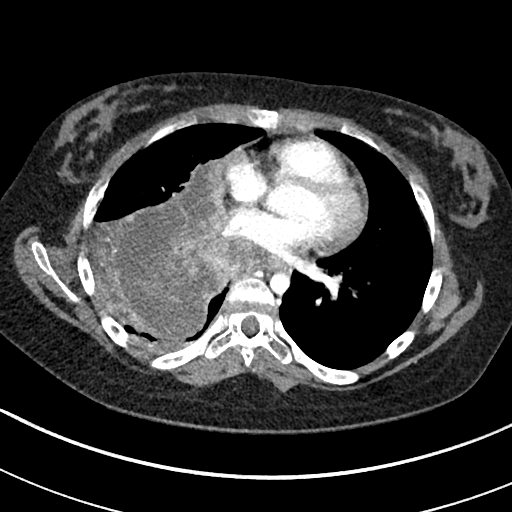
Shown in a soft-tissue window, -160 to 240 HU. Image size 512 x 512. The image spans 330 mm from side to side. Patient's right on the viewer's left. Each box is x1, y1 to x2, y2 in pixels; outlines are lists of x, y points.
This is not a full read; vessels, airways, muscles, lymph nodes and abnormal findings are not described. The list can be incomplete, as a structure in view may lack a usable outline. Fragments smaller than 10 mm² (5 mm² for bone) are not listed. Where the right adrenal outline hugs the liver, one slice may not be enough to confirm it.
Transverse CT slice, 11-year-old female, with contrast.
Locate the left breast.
Outline [385, 101, 413, 104, 436, 114, 467, 132, 489, 152, 509, 194, 507, 219, 499, 233, 489, 239, 468, 240, 448, 231, 427, 171, 364, 121, 368, 110]; 41.7 cm².
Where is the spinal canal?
Outline [248, 317, 256, 319, 258, 323, 257, 330, 253, 334, 247, 334, 242, 329, 242, 323].
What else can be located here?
Right breast: outline [178, 76, 216, 84, 223, 90, 223, 95, 169, 115, 132, 135, 105, 159, 84, 189, 62, 191, 47, 180, 41, 164, 44, 142, 56, 121, 69, 108, 119, 84]; 40.1 cm²
Right lung: outline [201, 124, 235, 124, 258, 128, 262, 133, 239, 143, 219, 157, 199, 161, 187, 178, 179, 181, 178, 189, 162, 201, 139, 207, 114, 219, 99, 221, 96, 218, 110, 181, 134, 156, 178, 130]; x1=208 y1=295 x2=223 y2=317; 28.2 cm²
Heart: outline [284, 133, 308, 134, 327, 142, 350, 161, 363, 180, 367, 194, 363, 227, 348, 244, 333, 253, 313, 258, 278, 255, 242, 235, 226, 217, 222, 191, 225, 158, 246, 143]; 60.9 cm²
Esophagus: x1=266 y1=255 x2=279 y2=268
Left lung: outline [321, 131, 334, 131, 361, 141, 383, 155, 398, 170, 411, 189, 432, 251, 431, 271, 421, 304, 409, 325, 378, 356, 351, 369, 329, 367, 307, 355, 280, 319, 282, 298, 294, 272, 322, 284, 332, 300, 338, 297, 342, 274, 329, 274, 318, 261, 350, 245, 360, 235, 368, 219, 369, 196, 362, 174, 344, 152, 318, 135]; 77.2 cm²
Bones: outline [35, 242, 43, 247, 49, 265, 57, 278, 77, 298, 77, 300, 75, 301, 71, 299, 54, 277, 46, 272, 40, 266, 32, 250, 32, 244]; outline [80, 258, 83, 260, 87, 260, 92, 272, 94, 287, 91, 294, 84, 289, 79, 276, 78, 260]; outline [102, 175, 107, 176, 107, 184, 101, 197, 95, 203, 96, 209, 91, 219, 88, 223, 84, 225, 83, 214, 86, 201, 97, 180]; outline [105, 317, 110, 317, 118, 323, 127, 334, 124, 346, 116, 343, 104, 329, 102, 325, 102, 320]; x1=150 y1=126 x2=173 y2=141; outline [251, 311, 269, 316, 274, 323, 280, 322, 298, 348, 316, 363, 334, 370, 352, 372, 357, 378, 343, 384, 325, 381, 298, 361, 293, 352, 290, 355, 291, 360, 283, 363, 261, 345, 251, 348, 253, 357, 248, 365, 241, 354, 244, 347, 239, 344, 227, 347, 212, 358, 206, 357, 204, 352, 200, 353, 173, 368, 163, 369, 152, 364, 157, 358, 183, 349, 198, 340, 220, 316, 228, 319, 232, 314] with a hole [247, 315, 254, 315, 260, 326, 259, 331, 251, 338, 247, 338, 241, 331, 241, 321] with a hole [274, 329, 289, 342, 291, 349, 276, 337]; outline [249, 278, 254, 278, 263, 283, 273, 297, 273, 305, 269, 303, 260, 303, 258, 301, 242, 301, 239, 299, 230, 301, 227, 298, 230, 295, 232, 288, 237, 282]; outline [252, 109, 276, 112, 277, 121, 275, 123, 275, 126, 274, 127, 270, 125, 269, 127, 263, 127, 256, 124, 248, 114, 249, 111]; outline [343, 126, 351, 126, 355, 128, 365, 138, 369, 139, 374, 143, 377, 147, 355, 136, 344, 133, 342, 131]; outline [406, 332, 411, 332, 413, 334, 411, 341, 396, 356, 390, 357, 387, 352, 388, 347, 394, 340]; outline [412, 184, 419, 187, 424, 192, 431, 206, 434, 222, 433, 239, 430, 226, 416, 199]; outline [436, 268, 440, 268, 442, 270, 439, 291, 431, 307, 425, 311, 423, 308, 424, 294, 430, 277]
Skin surface: outline [171, 72, 255, 74, 388, 94, 447, 117, 493, 155, 511, 185, 511, 327, 482, 374, 462, 395, 417, 415, 339, 431, 292, 435, 205, 431, 150, 421, 103, 407, 57, 379, 1, 336, 1, 194, 15, 178, 42, 132, 70, 106, 109, 86]